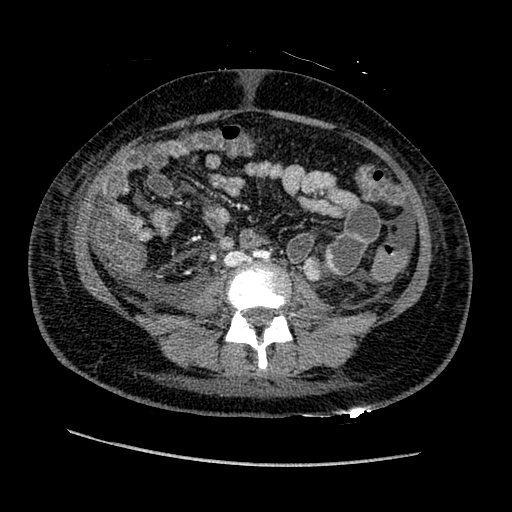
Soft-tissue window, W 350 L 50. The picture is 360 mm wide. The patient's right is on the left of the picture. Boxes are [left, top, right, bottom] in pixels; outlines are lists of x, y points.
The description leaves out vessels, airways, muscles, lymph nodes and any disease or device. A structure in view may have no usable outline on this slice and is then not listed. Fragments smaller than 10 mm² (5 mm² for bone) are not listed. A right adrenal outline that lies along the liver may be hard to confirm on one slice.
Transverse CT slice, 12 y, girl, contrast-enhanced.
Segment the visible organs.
- Large intestine: outline 97,202 104,205 122,226 138,235 143,241 147,255 147,265 136,277 131,279 116,277 94,253 88,238 88,225 93,207; [165, 122, 253, 157]; [353, 162, 406, 203]; [370, 238, 411, 281]
- Small intestine: [142, 151, 173, 197]; [150, 208, 179, 238]; [203, 205, 228, 233]; [205, 153, 222, 169]; [207, 174, 245, 197]; [239, 227, 268, 250]; outline 261,161 274,161 284,166 298,163 306,172 329,171 340,189 354,194 360,202 376,211 379,233 366,246 353,271 312,281 301,267 290,260 286,247 297,233 313,231 316,241 312,253 320,255 342,233 345,220 309,213 280,181 246,173 248,163
- Bones: outline 236,313 243,317 248,326 254,331 258,346 263,343 264,332 271,325 271,322 275,317 282,316 286,321 291,339 284,342 271,342 265,346 265,358 267,363 264,368 261,368 258,365 258,349 256,347 253,347 244,342 226,340 226,336; [229, 270, 283, 309]
- Skin surface: outline 226,68 297,72 348,92 379,113 414,145 451,192 463,218 471,250 473,277 469,310 463,335 450,361 432,381 411,395 380,409 366,406 351,408 330,417 232,418 179,413 125,399 95,385 63,365 44,341 30,298 28,247 36,213 52,181 93,135 151,90 181,76